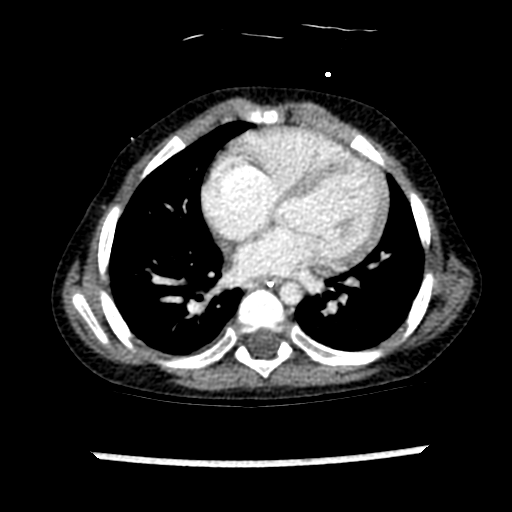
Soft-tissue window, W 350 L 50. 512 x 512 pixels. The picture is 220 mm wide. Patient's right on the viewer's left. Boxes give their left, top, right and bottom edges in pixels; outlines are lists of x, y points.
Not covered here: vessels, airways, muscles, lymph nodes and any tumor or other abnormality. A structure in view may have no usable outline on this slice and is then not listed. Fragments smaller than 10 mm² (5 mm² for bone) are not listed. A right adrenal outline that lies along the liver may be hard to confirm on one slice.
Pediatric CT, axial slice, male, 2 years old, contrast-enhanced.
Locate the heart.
Outline (280, 124) (309, 126) (333, 136) (371, 160) (385, 181) (387, 209) (381, 234) (371, 250) (347, 269) (304, 280) (265, 277) (236, 264) (212, 234) (202, 203) (204, 181) (212, 164) (238, 136).
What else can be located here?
- Right lung: outline (232, 122) (245, 122) (248, 127) (215, 152) (199, 187) (201, 216) (220, 255) (217, 267) (204, 273) (203, 282) (183, 276) (160, 275) (149, 267) (146, 269) (155, 285) (192, 288) (187, 298) (163, 295) (158, 299) (162, 303) (182, 304) (188, 319) (199, 320) (212, 299) (226, 292) (238, 290) (239, 299) (233, 313) (209, 341) (185, 353) (165, 351) (139, 337) (116, 303) (110, 274) (116, 228) (132, 196) (153, 171) (216, 128)
- Spinal canal: left=250, top=329, right=276, bottom=356
- Esophagus: left=262, top=278, right=280, bottom=290
- Left lung: outline (394, 185) (409, 207) (422, 258) (419, 284) (409, 307) (397, 326) (372, 345) (348, 346) (338, 341) (333, 331) (329, 336) (317, 322) (315, 328) (319, 335) (314, 336) (298, 320) (298, 307) (302, 303) (309, 306) (318, 301) (321, 307) (317, 312) (338, 326) (337, 316) (347, 313) (351, 292) (356, 290) (366, 295) (368, 292) (363, 287) (363, 279) (394, 254) (383, 247) (377, 250) (376, 258) (368, 260) (384, 236)
- Skeleton: outline (76, 294) (81, 295) (85, 300) (97, 325) (105, 335) (107, 340) (106, 342) (103, 342) (96, 335) (90, 324) (75, 306) (73, 302) (73, 297); outline (115, 207) (119, 211) (115, 221) (109, 256) (102, 273) (100, 271) (98, 262) (100, 234) (108, 214); outline (103, 292) (111, 300) (125, 323) (129, 331) (129, 336) (127, 339) (131, 344) (131, 347) (127, 346) (112, 329) (102, 307) (101, 295); outline (175, 136) (181, 140) (184, 146) (144, 175) (144, 171) (148, 164); outline (229, 328) (234, 332) (235, 340) (232, 345) (215, 361) (207, 365) (193, 368) (172, 367) (166, 365) (167, 362) (189, 358) (202, 354) (212, 345) (218, 343) (218, 340) (227, 332); outline (282, 342) (285, 342) (290, 347) (291, 351) (289, 355) (274, 367) (266, 376) (240, 361) (236, 356) (237, 350) (242, 346) (247, 351) (249, 357) (253, 360) (271, 361) (278, 357) (278, 350); left=239, top=290, right=282, bottom=331; left=251, top=111, right=277, bottom=123; outline (295, 326) (297, 326) (299, 330) (310, 340) (332, 350) (355, 353) (378, 352) (379, 354) (371, 361) (357, 365) (330, 365) (323, 363) (312, 358) (302, 347) (293, 340) (291, 333) (292, 329); left=351, top=135, right=383, bottom=164; outline (428, 274) (432, 278) (432, 285) (425, 311) (416, 326) (406, 335) (405, 334) (409, 326) (408, 319) (413, 303); left=411, top=194, right=430, bottom=242
- Outer skin contour: outline (237, 86) (312, 89) (365, 103) (390, 119) (431, 167) (477, 263) (481, 288) (475, 309) (463, 329) (422, 371) (393, 383) (315, 397) (267, 401) (190, 399) (111, 383) (89, 370) (66, 344) (52, 310) (54, 275) (68, 241) (112, 163) (132, 139) (182, 104) (208, 92)